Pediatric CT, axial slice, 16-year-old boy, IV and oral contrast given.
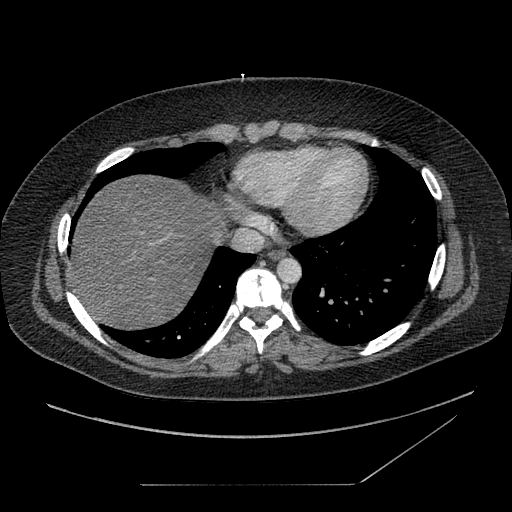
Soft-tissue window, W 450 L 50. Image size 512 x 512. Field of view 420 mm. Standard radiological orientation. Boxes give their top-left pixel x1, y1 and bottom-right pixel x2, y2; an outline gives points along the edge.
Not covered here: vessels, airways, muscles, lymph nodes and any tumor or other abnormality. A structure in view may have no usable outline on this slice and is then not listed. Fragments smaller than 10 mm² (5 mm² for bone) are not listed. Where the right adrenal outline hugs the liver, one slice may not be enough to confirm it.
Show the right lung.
Outline [197, 142, 218, 142, 224, 148, 182, 176, 170, 177, 156, 173, 132, 173, 106, 183, 87, 202, 84, 202, 86, 192, 100, 173, 132, 155, 156, 148, 180, 148]; outline [221, 246, 242, 254, 252, 254, 255, 260, 237, 277, 233, 296, 223, 318, 197, 348, 180, 357, 156, 357, 132, 349, 109, 334, 110, 328, 133, 332, 156, 328, 173, 320, 188, 304, 216, 250].
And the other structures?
Liver: outline [137, 174, 164, 176, 184, 182, 213, 203, 221, 215, 223, 231, 182, 311, 158, 325, 124, 330, 104, 325, 88, 314, 70, 285, 69, 258, 77, 222, 89, 201, 110, 182]
Heart: outline [312, 142, 349, 144, 371, 157, 377, 169, 378, 182, 366, 208, 348, 223, 293, 245, 242, 239, 225, 198, 226, 177, 233, 160, 252, 148]
Spinal canal: x1=251 y1=307 x2=270 y2=322
Esophagus: x1=270 y1=251 x2=280 y2=259
Left lung: outline [367, 146, 387, 150, 420, 174, 435, 205, 435, 252, 421, 293, 398, 323, 363, 343, 341, 345, 320, 336, 296, 312, 292, 294, 302, 277, 302, 265, 290, 250, 306, 240, 343, 228, 367, 210, 380, 182, 374, 160, 364, 149] with a hole [322, 286, 326, 294, 321, 298, 319, 289]
Bones: x1=58 y1=215 x2=69 y2=251; outline [69, 293, 77, 299, 96, 325, 102, 341, 90, 333, 77, 318, 68, 301]; outline [124, 148, 130, 148, 132, 151, 126, 157, 112, 165, 100, 171, 97, 170, 98, 166, 108, 156]; outline [252, 269, 267, 270, 275, 277, 281, 289, 280, 297, 291, 309, 298, 328, 297, 329, 282, 311, 273, 304, 252, 307, 246, 305, 232, 321, 224, 336, 208, 349, 204, 349, 226, 318, 230, 307, 236, 302, 238, 298, 236, 289, 240, 277]; outline [275, 315, 281, 319, 281, 324, 272, 330, 264, 338, 263, 347, 261, 351, 259, 351, 255, 339, 247, 330, 240, 325, 240, 321, 243, 318, 248, 318, 253, 322, 252, 327, 254, 329, 263, 329, 266, 327, 266, 322]; outline [402, 324, 407, 324, 408, 326, 406, 330, 397, 339, 385, 347, 370, 354, 365, 355, 362, 353, 370, 342]; outline [424, 169, 427, 169, 433, 175, 441, 192, 441, 196, 439, 198, 433, 195, 427, 185, 422, 175, 422, 171]; outline [441, 246, 443, 246, 445, 252, 443, 269, 437, 283, 433, 287, 430, 283, 429, 275, 438, 249]
Skin surface: outline [241, 76, 333, 78, 382, 88, 435, 112, 477, 149, 501, 187, 510, 222, 510, 290, 499, 330, 489, 341, 399, 379, 359, 391, 290, 401, 214, 403, 207, 400, 150, 399, 111, 389, 42, 357, 16, 336, 1, 290, 1, 221, 16, 191, 40, 159, 78, 125, 116, 104, 160, 90]